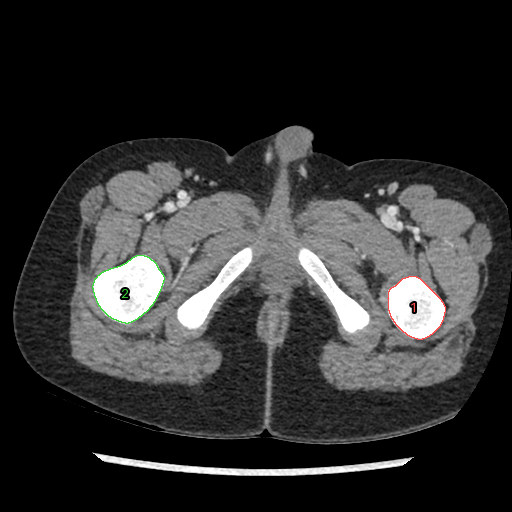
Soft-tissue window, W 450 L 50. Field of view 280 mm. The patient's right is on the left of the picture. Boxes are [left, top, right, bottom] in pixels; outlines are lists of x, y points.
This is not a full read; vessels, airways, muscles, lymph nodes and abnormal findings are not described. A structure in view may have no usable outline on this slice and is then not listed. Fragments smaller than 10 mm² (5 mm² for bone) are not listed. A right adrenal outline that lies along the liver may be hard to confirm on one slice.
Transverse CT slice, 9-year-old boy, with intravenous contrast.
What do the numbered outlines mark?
1: left proximal femur
2: right proximal femur
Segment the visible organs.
Right proximal femur: outline 136,255 144,255 153,260 163,274 164,280 149,309 137,319 125,323 111,318 100,308 92,285 94,279 101,272 119,266
Left proximal femur: outline 408,276 420,278 441,299 445,306 440,326 432,334 422,339 411,337 403,332 395,324 388,310 387,298 389,289 402,278
Other bones: outline 245,248 251,250 251,260 221,292 203,322 195,328 189,328 183,325 177,317 177,311 180,306 193,295 210,285 230,259; outline 303,248 309,250 318,257 335,284 368,314 369,320 361,329 349,332 343,327 333,304 325,292 300,263 298,257
Skin surface: outline 289,127 305,129 320,150 345,162 412,159 463,170 490,186 507,208 511,240 510,298 487,363 466,400 451,417 404,435 357,443 301,443 270,436 239,439 193,437 170,433 101,409 49,383 30,366 14,332 13,309 18,281 48,207 68,176 82,162 104,148 130,140 192,138 231,150